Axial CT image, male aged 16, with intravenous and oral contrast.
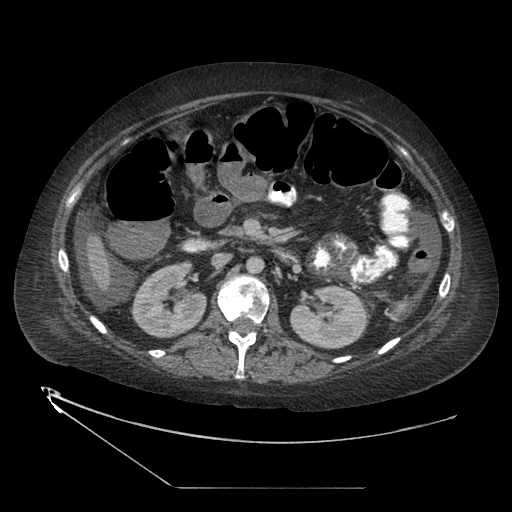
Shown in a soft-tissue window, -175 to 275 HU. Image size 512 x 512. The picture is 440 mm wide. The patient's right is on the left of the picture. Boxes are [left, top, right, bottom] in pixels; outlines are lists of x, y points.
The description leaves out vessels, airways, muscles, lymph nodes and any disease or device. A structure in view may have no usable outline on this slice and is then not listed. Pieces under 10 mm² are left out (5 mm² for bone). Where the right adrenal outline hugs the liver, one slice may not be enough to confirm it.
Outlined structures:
| Label | Position |
|---|---|
| Spinal canal | [233, 315, 252, 334] |
| Liver | [86, 233, 109, 292] |
| Spleen | [394, 296, 408, 316] |
| Duodenum | [174, 236, 219, 253]; [272, 245, 299, 264] |
| Small intestine | [184, 127, 215, 189]; [194, 190, 233, 228]; outline 228,139 247,157 244,169 246,172 254,172 266,180 280,178 289,180 294,184 297,196 291,207 280,207 269,201 244,201 231,194 219,183 216,173 217,156 221,146; outline 394,158 403,167 401,189 411,201 408,223 411,243 401,254 399,264 369,284 323,280 307,275 304,270 306,255 325,232 347,232 353,237 357,249 363,253 368,253 372,245 383,238 379,226 380,195 373,185 |
| Large intestine | outline 151,134 171,140 176,147 175,160 167,171 175,210 163,245 151,257 133,262 119,257 108,247 105,231 110,215 104,199 103,181 113,161 125,149; outline 291,99 308,100 317,110 345,116 380,136 390,150 386,166 372,180 351,188 317,185 304,173 300,160 293,169 278,175 260,171 234,138 232,125 258,105 279,104; [408, 247, 430, 272] |
| Right kidney | outline 182,263 189,264 190,269 183,283 165,295 163,305 171,308 190,294 202,293 205,296 203,314 195,325 175,335 165,337 150,335 136,323 132,314 136,292 142,283 156,271 171,264 |
| Left kidney | outline 327,286 338,286 354,293 361,301 367,317 367,323 361,335 353,342 338,348 325,348 309,343 298,336 290,325 291,311 297,305 310,307 324,320 331,318 335,307 319,300 314,292 315,289 |
| Bones | [58, 250, 68, 271]; [67, 190, 78, 205]; [90, 316, 106, 333]; [149, 350, 164, 357]; [217, 275, 269, 324]; outline 231,331 236,331 242,337 245,337 249,332 255,333 255,341 246,349 244,354 244,367 242,378 237,378 235,376 238,370 237,361 239,356 238,347 228,338; [333, 356, 350, 362]; outline 395,338 399,338 399,340 392,347 383,353 378,353 378,351 385,344; [439, 274, 449, 297]; outline 444,212 447,213 448,218 453,220 453,228 450,231 444,226 444,224 447,222 442,217 442,214 |
| Skin surface | outline 217,62 288,62 351,74 397,98 429,129 461,176 479,210 491,245 499,287 497,315 491,335 481,352 462,371 420,393 356,407 299,413 287,409 187,403 52,363 31,347 14,308 14,276 32,213 54,169 86,129 132,91 172,72 |